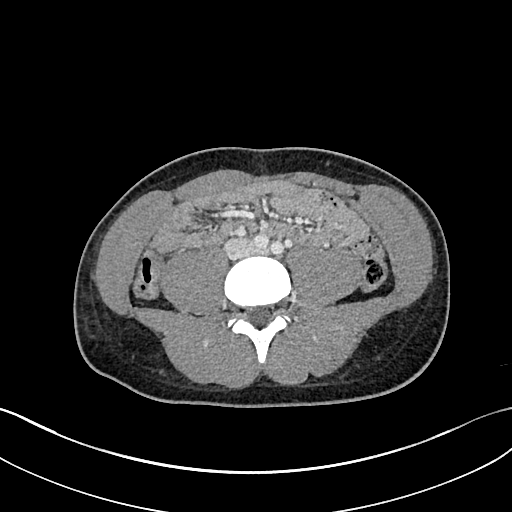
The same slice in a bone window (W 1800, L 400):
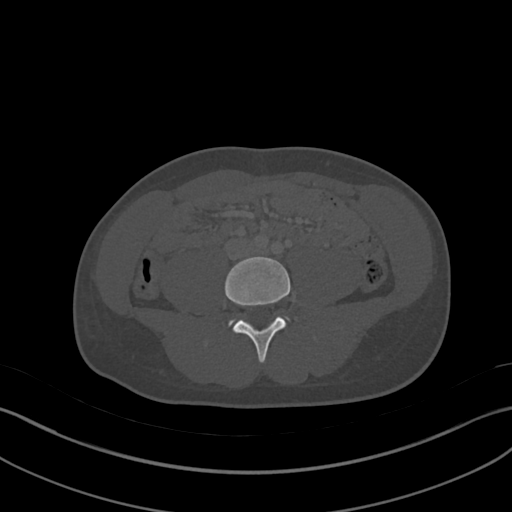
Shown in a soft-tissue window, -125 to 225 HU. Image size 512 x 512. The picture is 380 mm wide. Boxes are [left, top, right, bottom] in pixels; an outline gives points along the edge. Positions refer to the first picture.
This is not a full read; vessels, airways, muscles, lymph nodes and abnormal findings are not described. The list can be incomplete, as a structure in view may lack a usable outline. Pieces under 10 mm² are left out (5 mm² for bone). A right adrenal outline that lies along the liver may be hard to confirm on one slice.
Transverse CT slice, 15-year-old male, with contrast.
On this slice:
- Large intestine: outline 147,249 152,249 158,252 164,262 158,281 158,296 155,299 151,300 141,299 135,297 133,294 133,280 136,268 141,255; outline 369,257 378,257 387,264 387,276 385,280 377,288 365,293 362,291 360,284 363,272 363,263 365,259
- Small intestine: outline 266,180 284,180 333,192 370,227 383,246 383,256 370,255 361,259 344,247 303,245 288,237 272,235 269,231 272,220 287,222 308,232 316,232 319,224 308,216 282,215 265,200 258,208 250,202 202,209 192,221 194,228 203,229 213,228 223,219 250,219 257,224 253,233 240,225 218,244 187,247 172,253 163,253 148,246 165,220 186,200
- Bones: outline 254,256 274,259 283,266 290,283 290,291 286,296 273,303 261,305 240,305 226,296 224,285 229,271 238,262; outline 277,316 282,318 286,316 289,319 285,320 285,327 278,330 271,338 267,347 265,359 262,362 260,362 258,359 256,347 253,341 244,333 234,332 232,330 234,325 233,324 228,325 228,322 231,319 236,321 242,319 250,324 254,329 260,331 266,328
- Skin surface: outline 222,147 301,147 338,152 390,173 425,201 441,227 447,247 449,309 441,343 417,377 394,391 357,401 226,407 152,399 98,373 86,362 74,328 74,289 80,259 93,230 130,188 157,168 194,152